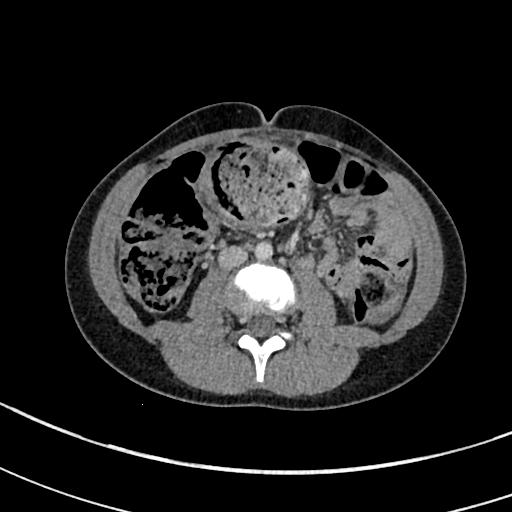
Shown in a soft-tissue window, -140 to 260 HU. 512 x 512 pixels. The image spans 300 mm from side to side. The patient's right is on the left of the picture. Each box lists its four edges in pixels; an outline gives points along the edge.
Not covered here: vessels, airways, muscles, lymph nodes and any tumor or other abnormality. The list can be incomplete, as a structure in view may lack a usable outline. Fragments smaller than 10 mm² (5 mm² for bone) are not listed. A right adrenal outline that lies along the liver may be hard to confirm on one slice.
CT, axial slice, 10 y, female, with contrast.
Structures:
Large intestine: outline (243, 135) (286, 143) (312, 140) (328, 144) (379, 171) (388, 181) (389, 188) (377, 197) (364, 198) (338, 195) (316, 186) (303, 213) (264, 235) (251, 235) (220, 224) (217, 235) (196, 263) (175, 308) (164, 313) (144, 309) (127, 294) (118, 278) (118, 231) (126, 205) (141, 183) (175, 156) (198, 146); outline (370, 267) (386, 272) (397, 283) (407, 289) (407, 294) (398, 313) (391, 320) (379, 325) (358, 324) (354, 321) (352, 315) (355, 276) (358, 271)
Small intestine: outline (388, 192) (401, 208) (409, 230) (412, 248) (409, 281) (404, 285) (384, 269) (362, 267) (353, 275) (348, 306) (317, 274) (316, 266) (326, 251) (320, 247) (322, 239) (310, 237) (307, 228) (321, 215) (335, 238) (339, 257) (337, 263) (343, 263) (355, 255) (355, 236) (376, 228) (376, 216) (374, 210) (369, 209) (363, 225) (348, 226) (346, 215) (333, 216) (330, 213) (329, 198) (350, 196) (375, 200)
Bones: left=234, top=263, right=294, bottom=310; outline (244, 335) (252, 337) (260, 346) (275, 335) (279, 336) (285, 343) (282, 348) (274, 350) (269, 354) (265, 363) (262, 381) (258, 381) (256, 379) (256, 364) (252, 353) (247, 348) (241, 347) (238, 343) (239, 339)
Skin surface: outline (221, 102) (243, 102) (265, 112) (298, 105) (319, 106) (339, 112) (389, 146) (441, 201) (461, 240) (466, 269) (465, 293) (448, 341) (414, 378) (379, 397) (336, 409) (293, 411) (267, 407) (215, 407) (173, 399) (133, 382) (105, 362) (86, 341) (72, 315) (64, 277) (68, 237) (80, 208) (97, 184) (136, 149) (182, 116)